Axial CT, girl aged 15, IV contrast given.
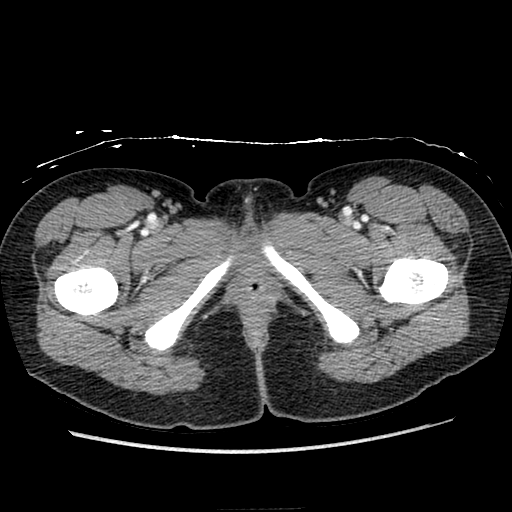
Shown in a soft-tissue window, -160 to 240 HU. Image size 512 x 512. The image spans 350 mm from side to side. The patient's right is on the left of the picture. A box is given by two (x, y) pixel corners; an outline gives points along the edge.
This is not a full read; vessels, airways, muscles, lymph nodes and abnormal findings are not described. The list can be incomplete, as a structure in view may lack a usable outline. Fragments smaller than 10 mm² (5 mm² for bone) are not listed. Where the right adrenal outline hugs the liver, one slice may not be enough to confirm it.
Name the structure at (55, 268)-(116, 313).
Upper right femur.
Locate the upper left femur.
At (379, 259)-(446, 302).
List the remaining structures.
- Rectum: (246, 307)-(264, 343)
- Remaining bones: outline (228, 259) (229, 263) (225, 272) (186, 316) (178, 331) (175, 341) (169, 347) (162, 350) (151, 347) (145, 340) (146, 331) (164, 316) (181, 306) (195, 291) (205, 276); outline (267, 246) (272, 247) (281, 258) (296, 268) (326, 302) (341, 311) (356, 324) (358, 327) (358, 334) (351, 341) (339, 342) (330, 335) (327, 322) (314, 303) (271, 263) (264, 251)
- Body surface (skin): outline (386, 158) (421, 160) (456, 175) (487, 204) (510, 241) (510, 296) (497, 338) (484, 358) (461, 373) (402, 405) (366, 417) (304, 423) (265, 414) (244, 425) (199, 432) (190, 429) (152, 431) (133, 427) (57, 393) (36, 379) (26, 367) (1, 295) (0, 241) (27, 200) (56, 178) (90, 168) (133, 168) (179, 180) (198, 194) (204, 194) (227, 180) (240, 178) (276, 180) (300, 191) (316, 176) (332, 168)